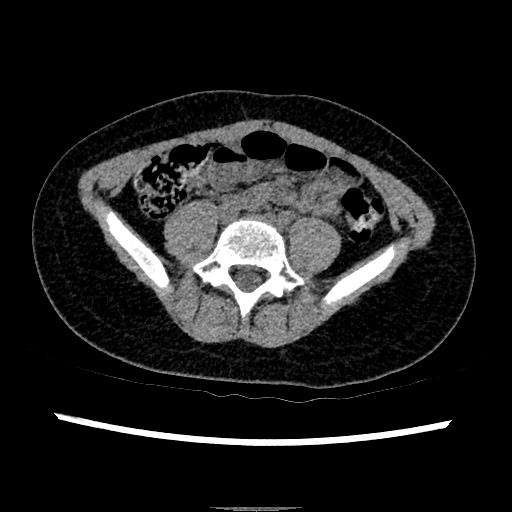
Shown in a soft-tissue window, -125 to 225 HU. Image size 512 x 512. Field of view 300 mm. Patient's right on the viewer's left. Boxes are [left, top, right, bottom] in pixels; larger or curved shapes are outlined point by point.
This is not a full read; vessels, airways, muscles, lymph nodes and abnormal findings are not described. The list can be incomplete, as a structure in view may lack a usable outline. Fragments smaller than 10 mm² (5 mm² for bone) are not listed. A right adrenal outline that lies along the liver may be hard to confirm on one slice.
Pediatric CT, axial slice, 9 y, girl.
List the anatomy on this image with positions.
Large intestine at outline 199,141 208,143 211,152 198,173 187,199 163,219 148,219 142,213 134,187 133,179 136,171 155,154 178,144; outline 350,187 359,188 367,196 378,197 384,205 384,215 382,219 373,228 372,236 364,242 355,242 349,237 349,226 341,204 341,196 344,191. The small intestine is at outline 255,129 272,130 287,140 340,156 360,170 362,181 349,185 340,193 341,212 336,217 301,213 291,206 272,202 252,208 237,208 224,203 222,196 225,193 272,181 275,178 271,172 226,190 218,190 207,181 197,185 199,175 218,146 233,144. The bones are at outline 110,212 159,260 168,279 166,285 163,287 159,286 115,238 110,231 107,221 107,217; outline 240,221 261,222 273,228 281,237 283,252 290,269 303,281 290,289 285,287 280,296 267,290 263,292 244,315 234,292 227,284 214,286 194,270 196,264 214,252 222,233 233,223 with a hole 238,263 255,263 266,268 271,277 254,291 242,292 227,272 230,265; outline 389,248 393,250 393,256 388,264 378,274 348,294 329,303 326,301 325,297 339,281 374,260. Skin surface at outline 207,90 302,94 337,102 391,131 447,182 471,228 475,270 471,292 461,316 433,351 413,365 375,381 315,390 155,373 100,351 63,321 42,287 32,249 34,208 50,171 70,148 103,126 152,104.